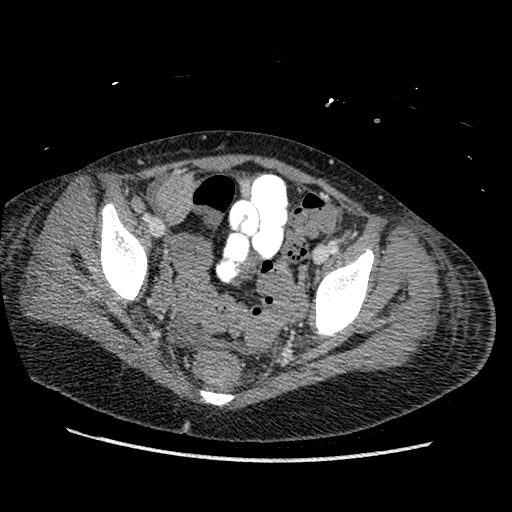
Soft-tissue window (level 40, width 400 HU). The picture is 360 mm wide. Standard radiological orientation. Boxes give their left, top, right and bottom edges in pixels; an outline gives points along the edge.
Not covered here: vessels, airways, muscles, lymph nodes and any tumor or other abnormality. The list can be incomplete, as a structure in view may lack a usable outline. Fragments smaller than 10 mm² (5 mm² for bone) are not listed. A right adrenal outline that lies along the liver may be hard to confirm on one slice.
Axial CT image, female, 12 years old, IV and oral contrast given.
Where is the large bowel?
Outline (213, 173) (233, 176) (239, 191) (215, 230) (208, 280) (216, 291) (247, 306) (262, 297) (256, 286) (258, 270) (263, 262) (275, 259) (280, 253) (288, 218) (301, 197) (306, 192) (317, 192) (332, 200) (337, 209) (338, 219) (332, 231) (325, 237) (310, 241) (308, 255) (295, 269) (299, 290) (297, 303) (286, 324) (265, 349) (251, 348) (241, 336) (236, 340) (228, 335) (212, 337) (199, 325) (182, 319) (178, 313) (171, 263) (174, 236) (160, 211) (148, 201) (147, 186) (153, 178) (165, 174).
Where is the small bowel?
Outline (265, 173) (279, 176) (289, 187) (289, 205) (281, 244) (273, 257) (259, 264) (251, 282) (226, 283) (216, 275) (216, 267) (230, 234) (230, 210) (241, 193) (241, 180).
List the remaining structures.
- Rectum: left=192, top=343, right=245, bottom=387
- Bone: outline (107, 204) (113, 206) (121, 224) (139, 242) (146, 255) (146, 272) (137, 294) (132, 299) (126, 299) (117, 293) (111, 287) (102, 269) (102, 212); left=201, top=391, right=233, bottom=404; outline (368, 249) (373, 254) (373, 261) (368, 276) (366, 293) (357, 315) (345, 327) (333, 334) (319, 333) (315, 323) (315, 299) (319, 285) (329, 273) (349, 265)
- Body surface (skin): outline (208, 130) (269, 134) (328, 154) (380, 186) (457, 245) (482, 274) (493, 301) (495, 334) (489, 355) (480, 370) (450, 393) (384, 425) (334, 439) (279, 445) (211, 443) (150, 431) (82, 407) (38, 385) (20, 354) (1, 295) (1, 217) (7, 204) (37, 184) (78, 170) (119, 150) (169, 136)